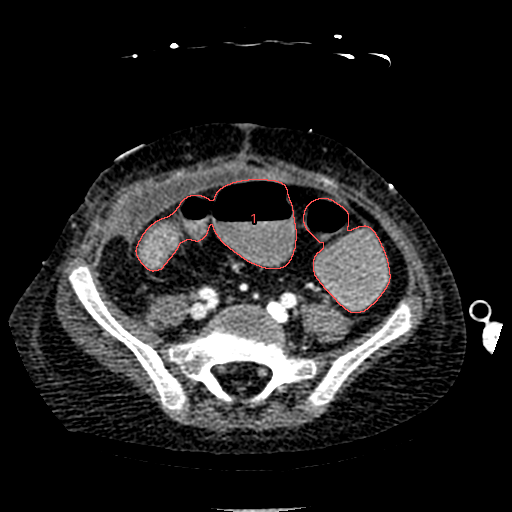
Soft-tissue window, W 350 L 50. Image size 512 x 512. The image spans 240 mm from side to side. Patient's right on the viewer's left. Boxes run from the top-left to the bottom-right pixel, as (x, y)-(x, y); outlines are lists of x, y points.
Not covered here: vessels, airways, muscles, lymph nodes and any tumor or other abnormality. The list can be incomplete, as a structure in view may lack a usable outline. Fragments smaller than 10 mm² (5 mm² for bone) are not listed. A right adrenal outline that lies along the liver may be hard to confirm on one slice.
Axial CT, 4 y, male, IV contrast given.
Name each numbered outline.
1: large intestine
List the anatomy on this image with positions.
- Large intestine: outline (248, 179) (275, 180) (287, 189) (296, 240) (291, 259) (285, 266) (265, 268) (247, 261) (220, 240) (211, 224) (202, 239) (181, 242) (161, 269) (152, 271) (140, 262) (135, 250) (142, 234) (155, 221) (171, 214) (184, 198) (201, 195) (212, 200) (223, 186); outline (318, 198) (331, 199) (347, 211) (348, 230) (364, 225) (370, 227) (383, 247) (389, 267) (389, 282) (377, 300) (364, 311) (350, 312) (345, 309) (314, 275) (313, 259) (323, 243) (306, 229) (303, 214) (306, 206)
- Bones: outline (80, 268) (87, 269) (95, 290) (109, 314) (129, 334) (150, 346) (161, 360) (166, 371) (175, 379) (184, 396) (179, 408) (173, 409) (162, 401) (154, 381) (133, 351) (123, 341) (111, 334) (88, 311) (70, 278) (72, 273); outline (213, 333) (228, 334) (265, 346) (273, 344) (288, 360) (312, 362) (315, 371) (310, 377) (284, 382) (265, 397) (253, 402) (251, 400) (260, 394) (271, 380) (272, 369) (264, 363) (250, 359) (216, 363) (209, 371) (230, 398) (227, 401) (213, 393) (202, 381) (187, 377) (178, 368) (177, 362) (170, 358) (171, 348) (191, 344); outline (402, 305) (407, 307) (410, 314) (409, 327) (396, 337) (378, 346) (360, 361) (347, 374) (331, 398) (324, 403) (315, 404) (310, 398) (328, 374) (334, 362) (362, 345) (381, 330)
- Skin surface: outline (212, 122) (289, 127) (327, 136) (358, 155) (417, 212) (451, 269) (464, 302) (462, 314) (467, 329) (467, 351) (459, 372) (449, 389) (434, 404) (407, 421) (371, 437) (311, 451) (259, 455) (193, 453) (124, 443) (76, 431) (56, 415) (35, 384) (18, 349) (12, 330) (16, 303) (90, 186) (115, 159) (136, 146) (177, 130)